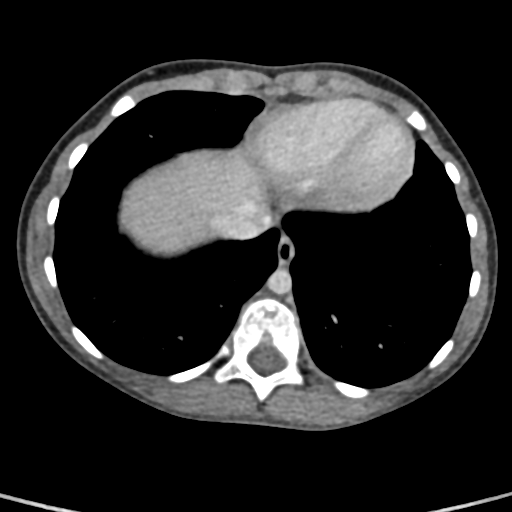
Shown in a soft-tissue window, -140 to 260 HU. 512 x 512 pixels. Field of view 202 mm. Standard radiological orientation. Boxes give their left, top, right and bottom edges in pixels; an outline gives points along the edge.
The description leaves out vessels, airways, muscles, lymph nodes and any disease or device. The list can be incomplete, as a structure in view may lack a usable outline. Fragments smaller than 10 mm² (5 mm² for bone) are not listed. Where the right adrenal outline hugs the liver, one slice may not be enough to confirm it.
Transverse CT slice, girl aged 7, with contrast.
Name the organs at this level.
Right lung, liver, heart, spinal canal, esophagus and left lung.
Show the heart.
Outline (348, 97) (366, 99) (383, 106) (395, 114) (409, 131) (413, 162) (400, 188) (380, 203) (351, 211) (307, 207) (276, 195) (252, 167) (249, 143) (254, 129) (265, 118) (285, 108); 23.4 cm².
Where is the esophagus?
At left=278, top=238, right=293, bottom=264.
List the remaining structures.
Right lung: outline (165, 92) (249, 96) (260, 100) (262, 107) (234, 143) (196, 145) (171, 151) (127, 179) (119, 190) (113, 210) (117, 238) (145, 260) (165, 264) (183, 260) (222, 242) (253, 240) (269, 230) (277, 231) (279, 236) (275, 245) (277, 264) (239, 306) (229, 332) (215, 352) (201, 363) (182, 371) (152, 373) (113, 359) (74, 322) (58, 284) (54, 248) (60, 202) (70, 187) (78, 163) (116, 119) (141, 102); 52.2 cm²
Liver: outline (201, 151) (243, 152) (254, 175) (267, 190) (268, 198) (265, 201) (250, 199) (223, 214) (214, 215) (210, 222) (217, 235) (212, 239) (174, 254) (150, 251) (121, 227) (120, 212) (127, 189) (149, 170) (180, 156); 15.7 cm²
Spinal canal: outline (260, 346) (269, 346) (274, 348) (278, 352) (280, 356) (280, 364) (274, 371) (269, 373) (260, 373) (256, 371) (251, 365) (250, 356) (252, 352)
Left lung: outline (419, 143) (423, 143) (443, 167) (465, 220) (471, 267) (467, 294) (451, 334) (423, 366) (385, 385) (355, 385) (327, 373) (308, 348) (290, 270) (296, 256) (296, 245) (287, 233) (284, 221) (294, 214) (339, 218) (371, 216) (393, 202) (414, 175); 44.9 cm²
Bones: left=44, top=257, right=55, bottom=286; left=47, top=198, right=58, bottom=223; left=68, top=144, right=86, bottom=168; outline (73, 328) (79, 330) (89, 340) (100, 353) (101, 357) (96, 357) (90, 353) (76, 339) (72, 330); left=112, top=96, right=134, bottom=115; left=170, top=362, right=209, bottom=382; outline (265, 299) (283, 305) (294, 317) (293, 322) (298, 331) (295, 368) (301, 381) (278, 383) (260, 399) (251, 383) (242, 377) (231, 377) (220, 382) (215, 377) (234, 355) (234, 334) (241, 324) (242, 316) (250, 305) with a hole (258, 343) (275, 345) (288, 360) (287, 367) (267, 377) (258, 375) (246, 362) (247, 353); left=336, top=382, right=366, bottom=397; left=407, top=111, right=425, bottom=129; left=430, top=340, right=452, bottom=367; left=446, top=162, right=460, bottom=183; left=466, top=214, right=477, bottom=236; left=470, top=271, right=480, bottom=296
Skin surface: outline (198, 58) (260, 65) (302, 62) (353, 64) (397, 80) (433, 111) (461, 151) (481, 189) (497, 242) (497, 281) (489, 320) (473, 352) (442, 383) (392, 411) (337, 429) (304, 431) (200, 421) (167, 413) (135, 399) (79, 363) (48, 332) (26, 294) (16, 255) (18, 220) (30, 183) (54, 145) (121, 82) (158, 64)